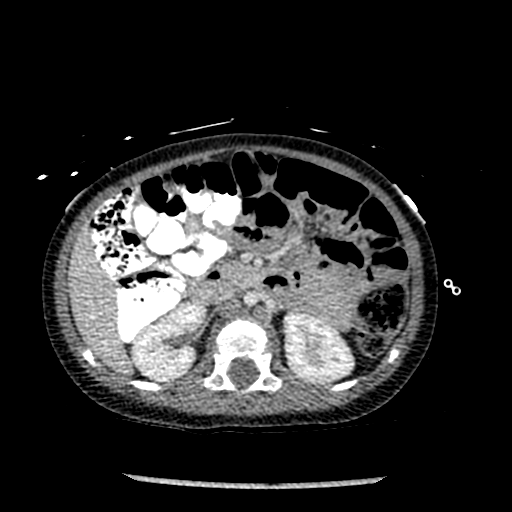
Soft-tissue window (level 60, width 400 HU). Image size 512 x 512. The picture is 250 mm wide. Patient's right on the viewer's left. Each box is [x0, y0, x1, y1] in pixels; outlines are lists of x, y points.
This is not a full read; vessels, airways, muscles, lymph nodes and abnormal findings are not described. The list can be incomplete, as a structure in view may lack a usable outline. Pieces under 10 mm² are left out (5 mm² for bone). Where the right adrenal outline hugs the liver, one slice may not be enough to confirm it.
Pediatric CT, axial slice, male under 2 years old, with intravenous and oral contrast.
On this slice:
The vertebral canal is at [227, 357, 259, 387]. Liver at outline 82,226 86,227 91,254 113,291 115,330 133,371 128,376 116,373 98,359 80,335 73,318 68,271 72,248. The duodenum is at outline 230,260 254,267 273,267 288,270 292,279 291,293 287,297 274,297 257,287 247,286 241,288 231,287 219,294 210,303 202,302 190,296 189,288 196,280 215,265. The small bowel is at outline 238,148 307,160 365,184 389,208 395,219 409,256 409,279 387,280 364,289 353,302 351,329 342,332 310,313 278,308 280,300 292,295 294,277 287,267 269,263 302,241 296,229 291,229 271,251 228,253 197,276 183,273 150,250 132,220 132,203 140,182 192,160 229,158. Large bowel: outline 134,184 138,186 131,202 131,224 150,252 185,277 186,294 178,304 144,325 127,344 120,339 116,326 114,286 94,257 87,225 101,203 118,190; outline 393,281 404,281 408,286 407,315 401,331 384,352 377,358 371,358 362,354 355,344 355,304 367,289. The right kidney is at outline 191,299 198,301 206,309 203,328 193,333 171,337 167,342 177,349 184,344 192,345 196,349 196,358 192,367 176,380 149,379 138,370 131,358 132,342 144,328. Left kidney: outline 294,311 321,321 342,336 354,359 353,369 347,375 331,382 317,382 295,374 288,367 283,319 286,313. Bone: [83, 349, 96, 365]; [131, 381, 159, 390]; outline 237,319 255,323 265,332 267,341 262,353 271,355 269,372 281,381 281,385 274,391 270,389 246,391 260,375 254,360 246,354 234,357 226,370 226,375 234,389 212,389 204,385 204,379 209,377 215,368 214,354 220,352 216,338 224,327; [332, 380, 356, 390]; [388, 349, 398, 361]. The body surface (skin) is at outline 229,131 287,133 342,148 373,166 396,185 412,201 423,219 440,282 431,340 420,363 401,389 365,416 334,424 197,430 138,423 120,417 90,399 68,375 52,347 42,307 42,272 54,230 73,198 106,171 132,157 177,140.